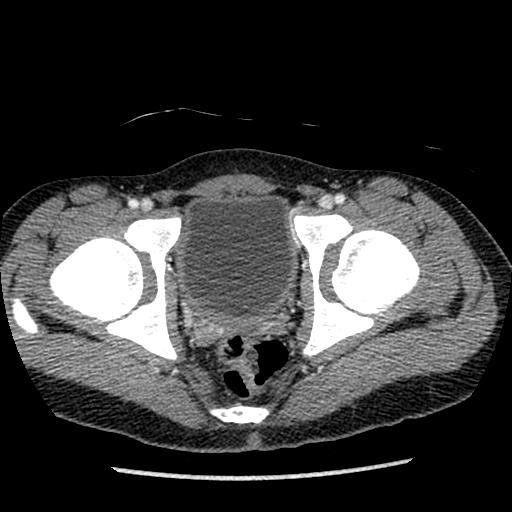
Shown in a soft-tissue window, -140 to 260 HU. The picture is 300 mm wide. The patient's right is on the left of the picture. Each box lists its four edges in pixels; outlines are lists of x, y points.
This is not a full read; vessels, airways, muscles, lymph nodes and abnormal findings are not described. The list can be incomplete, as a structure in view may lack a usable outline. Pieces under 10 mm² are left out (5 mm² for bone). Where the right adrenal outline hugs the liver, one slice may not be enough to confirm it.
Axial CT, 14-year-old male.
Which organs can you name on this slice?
Urinary bladder, rectum, right femoral head and left femoral head.
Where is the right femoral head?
Outline (16, 301) (23, 305) (27, 312) (27, 315) (34, 324) (34, 329) (28, 329) (22, 326) (17, 321) (13, 310) (13, 306); outline (101, 238) (112, 239) (128, 247) (137, 257) (143, 276) (141, 294) (135, 304) (125, 313) (110, 319) (93, 317) (74, 309) (58, 297) (50, 284) (55, 269) (70, 254) (84, 243); about 20.5 cm² on this slice.
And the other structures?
Urinary bladder: outline (266, 194) (287, 199) (288, 220) (298, 256) (293, 291) (277, 311) (257, 324) (232, 327) (202, 317) (186, 304) (176, 267) (186, 205) (199, 197); about 47.1 cm² on this slice
Rectum: outline (233, 333) (282, 336) (288, 340) (292, 348) (292, 358) (285, 372) (269, 387) (246, 401) (236, 399) (229, 394) (215, 370) (216, 347) (223, 337); about 13.9 cm² on this slice
Left femoral head: outline (370, 230) (382, 231) (395, 237) (413, 258) (418, 277) (413, 288) (385, 311) (364, 313) (341, 298) (334, 286) (333, 274) (339, 265) (346, 240) (354, 234); about 18.2 cm² on this slice
Other bones: outline (172, 217) (180, 219) (180, 231) (175, 243) (164, 257) (166, 264) (164, 293) (166, 326) (176, 354) (175, 359) (150, 352) (138, 343) (111, 334) (106, 329) (108, 324) (127, 317) (142, 305) (151, 303) (157, 293) (156, 275) (150, 254) (131, 245) (124, 238) (124, 234) (135, 221); left=211, top=406, right=268, bottom=423; outline (333, 214) (344, 218) (352, 229) (335, 243) (329, 243) (323, 250) (318, 277) (319, 290) (326, 301) (339, 303) (347, 310) (371, 318) (374, 322) (371, 327) (308, 355) (304, 353) (304, 349) (310, 339) (314, 315) (313, 280) (309, 253) (296, 233) (294, 218) (297, 215)
Outer skin contour: outline (225, 148) (276, 152) (333, 168) (390, 170) (417, 176) (454, 195) (476, 216) (510, 257) (510, 298) (485, 368) (462, 401) (432, 415) (337, 441) (268, 452) (212, 455) (160, 449) (83, 427) (62, 418) (49, 406) (24, 364) (1, 300) (3, 214) (25, 193) (47, 182) (81, 176) (147, 174) (200, 152)